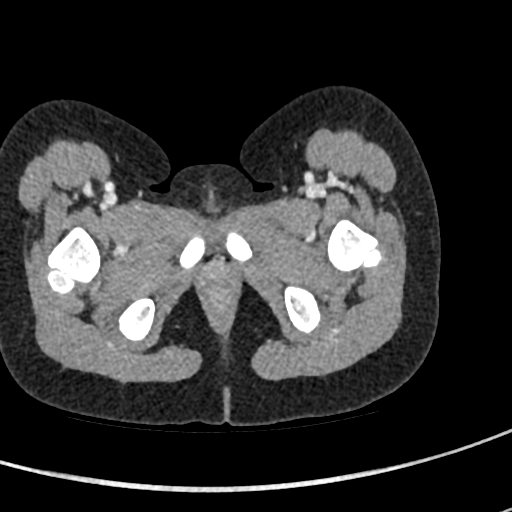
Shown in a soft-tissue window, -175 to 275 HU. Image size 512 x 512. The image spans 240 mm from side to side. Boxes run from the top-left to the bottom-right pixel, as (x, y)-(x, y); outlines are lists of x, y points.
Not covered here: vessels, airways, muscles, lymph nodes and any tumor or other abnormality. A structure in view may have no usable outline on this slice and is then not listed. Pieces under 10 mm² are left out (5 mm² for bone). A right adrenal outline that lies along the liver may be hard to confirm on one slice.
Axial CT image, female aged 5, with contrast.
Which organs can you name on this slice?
Right proximal femur, rectum and left proximal femur.
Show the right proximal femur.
Outline (78, 226) (89, 235) (95, 244) (100, 257) (100, 266) (90, 282) (77, 282) (70, 291) (60, 294) (54, 291) (48, 282) (48, 274) (51, 270) (47, 264) (47, 258) (58, 243); 5.5 cm².
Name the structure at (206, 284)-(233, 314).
Rectum.
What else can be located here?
- Left proximal femur: (327, 219)-(380, 271); 4.6 cm²
- Other bones: (119, 298)-(154, 340); (180, 236)-(204, 268); (226, 232)-(252, 261); (284, 286)-(320, 332)
- Skin surface: outline (329, 85) (360, 88) (383, 101) (413, 139) (433, 189) (441, 246) (437, 326) (424, 360) (404, 384) (367, 406) (342, 414) (269, 425) (227, 426) (144, 425) (89, 417) (43, 403) (15, 381) (1, 365) (0, 355) (0, 144) (1, 136) (24, 113) (38, 104) (56, 99) (87, 102) (146, 133) (174, 164) (190, 166) (233, 159) (251, 132) (269, 115) (295, 97)